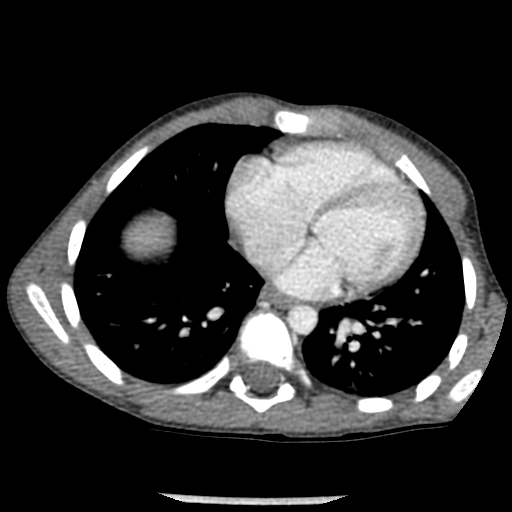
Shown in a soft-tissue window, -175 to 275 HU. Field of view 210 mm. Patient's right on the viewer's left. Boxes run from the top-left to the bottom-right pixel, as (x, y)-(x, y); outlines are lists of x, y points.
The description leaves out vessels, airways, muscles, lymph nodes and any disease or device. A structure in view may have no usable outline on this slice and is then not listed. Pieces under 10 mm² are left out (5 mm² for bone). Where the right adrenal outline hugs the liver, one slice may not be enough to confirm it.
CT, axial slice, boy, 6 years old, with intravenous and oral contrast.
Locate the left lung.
Outline (320, 326) (324, 326) (333, 339) (331, 343) (333, 352) (329, 361) (333, 373) (328, 377) (320, 377) (316, 375) (308, 367) (304, 356) (304, 342); (344, 308)-(363, 317); outline (430, 208) (445, 224) (461, 266) (463, 304) (459, 323) (449, 348) (431, 370) (413, 381) (381, 383) (360, 363) (358, 353) (365, 338) (378, 343) (386, 327) (406, 324) (413, 328) (423, 323) (413, 317) (382, 317) (387, 307) (378, 298) (406, 274) (420, 255).
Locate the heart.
Outline (307, 136) (341, 138) (382, 157) (407, 178) (423, 206) (423, 235) (410, 265) (395, 280) (356, 299) (315, 301) (276, 287) (244, 256) (228, 224) (225, 194) (241, 157) (273, 141).
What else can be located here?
- Right lung: outline (207, 123) (264, 126) (278, 132) (265, 147) (242, 156) (236, 162) (224, 195) (227, 241) (256, 271) (262, 284) (232, 344) (212, 367) (184, 381) (148, 381) (122, 369) (103, 351) (89, 331) (74, 289) (76, 262) (92, 218) (133, 169) (170, 138) (188, 128) with a hole (148, 209) (170, 215) (176, 222) (177, 233) (176, 243) (164, 259) (143, 264) (127, 257) (120, 246) (120, 236) (135, 215); (153, 219)-(164, 229)
- Liver: outline (152, 212) (168, 216) (173, 221) (175, 227) (173, 245) (163, 253) (152, 257) (137, 257) (128, 254) (124, 250) (122, 243) (125, 229) (135, 218)
- Vertebral canal: outline (257, 363) (269, 364) (277, 372) (277, 383) (273, 388) (268, 391) (257, 391) (253, 389) (247, 381) (246, 374) (248, 369) (252, 365)
- Esophagus: (272, 292)-(296, 309)
- Bone: outline (32, 284) (37, 286) (43, 292) (49, 306) (68, 338) (67, 342) (64, 342) (58, 337) (32, 303) (27, 290) (28, 287); (61, 284)-(79, 326); (68, 221)-(85, 263); outline (87, 344) (96, 347) (117, 367) (120, 373) (121, 383) (118, 384) (112, 381) (97, 368) (87, 353) (85, 347); outline (143, 148) (147, 149) (141, 158) (123, 179) (116, 186) (108, 191) (107, 185) (112, 174) (132, 155); outline (225, 358) (227, 358) (228, 360) (227, 371) (206, 390) (196, 393) (176, 392) (176, 389) (208, 374) (215, 369); outline (236, 376) (239, 376) (241, 378) (243, 384) (246, 387) (244, 393) (249, 398) (271, 399) (277, 395) (280, 386) (286, 383) (289, 384) (293, 389) (292, 397) (287, 400) (272, 404) (264, 411) (259, 412) (250, 404) (238, 397) (235, 394) (235, 392) (230, 388) (230, 384); outline (261, 313) (270, 315) (278, 320) (287, 333) (292, 349) (292, 362) (289, 369) (273, 364) (267, 360) (253, 360) (243, 350) (241, 346) (242, 331) (251, 318); (276, 111)-(310, 132); (301, 371)-(308, 383); (358, 398)-(391, 412); outline (403, 155) (407, 157) (422, 177) (429, 190) (428, 193) (419, 187) (405, 172) (396, 165) (396, 162); (416, 375)-(440, 401); (449, 334)-(467, 368); (450, 370)-(480, 401); (463, 258)-(476, 308)
- Body surface (skin): outline (240, 92) (299, 103) (356, 106) (377, 112) (431, 142) (465, 176) (475, 200) (485, 251) (506, 299) (506, 310) (477, 383) (458, 411) (446, 422) (426, 429) (358, 434) (319, 442) (176, 431) (124, 413) (65, 381) (39, 359) (21, 336) (5, 302) (8, 280) (29, 247) (86, 181) (121, 146) (164, 115) (204, 98)